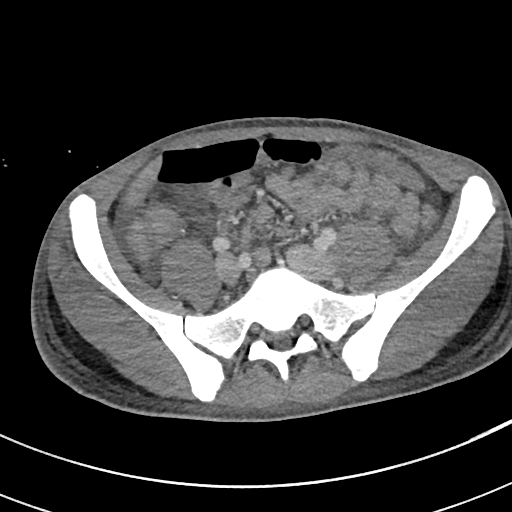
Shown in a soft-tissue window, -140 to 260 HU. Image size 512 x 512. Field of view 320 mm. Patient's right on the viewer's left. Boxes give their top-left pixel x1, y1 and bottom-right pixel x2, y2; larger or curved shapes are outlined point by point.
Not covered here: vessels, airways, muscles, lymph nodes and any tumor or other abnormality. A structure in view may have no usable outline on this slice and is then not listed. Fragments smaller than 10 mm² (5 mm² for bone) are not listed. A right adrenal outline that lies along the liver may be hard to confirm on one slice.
CT, axial slice, boy, 16 years old, contrast given.
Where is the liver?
Outline [156, 156, 159, 156, 159, 165, 153, 176, 153, 184, 143, 205, 136, 208, 126, 207, 122, 205, 122, 196, 132, 180, 141, 169]; x1=125 y1=216 x2=153 y2=261.
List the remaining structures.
Small intestine: outline [262, 203, 267, 203, 270, 205, 274, 211, 274, 215, 269, 221, 254, 225, 251, 228, 249, 243, 242, 249, 238, 244, 242, 226, 250, 212]; x1=253 y1=246 x2=271 y2=267; outline [337, 160, 363, 164, 404, 192, 410, 190, 418, 195, 418, 226, 413, 240, 399, 237, 374, 209, 347, 214, 335, 207, 309, 220, 302, 228, 297, 228, 293, 224, 296, 214, 265, 188, 265, 178, 271, 172, 285, 182, 296, 180, 308, 172, 325, 176]
Large intestine: x1=143 y1=206 x2=185 y2=244; outline [252, 136, 307, 139, 329, 146, 356, 144, 387, 150, 401, 156, 419, 172, 425, 181, 425, 189, 413, 189, 372, 169, 363, 161, 345, 158, 334, 159, 325, 173, 315, 171, 310, 163, 296, 165, 295, 174, 289, 179, 285, 179, 275, 167, 257, 168, 251, 173, 257, 182, 253, 194, 243, 206, 236, 208, 214, 205, 195, 184, 156, 183, 161, 152, 165, 149]; x1=421 y1=203 x2=438 y2=229
Bones: outline [471, 176, 478, 176, 487, 184, 494, 212, 477, 237, 397, 317, 381, 345, 377, 367, 364, 380, 354, 379, 342, 351, 372, 314, 355, 319, 333, 341, 315, 330, 312, 318, 302, 313, 289, 328, 278, 331, 253, 321, 230, 357, 219, 355, 191, 339, 194, 346, 221, 365, 223, 379, 214, 398, 209, 401, 203, 401, 193, 393, 182, 365, 155, 328, 85, 267, 74, 245, 69, 215, 70, 204, 75, 198, 81, 194, 91, 198, 95, 203, 103, 248, 121, 284, 145, 305, 181, 316, 183, 323, 188, 315, 210, 316, 224, 310, 243, 297, 261, 274, 281, 267, 327, 290, 348, 296, 372, 293, 377, 297, 405, 285, 429, 268, 444, 249, 456, 220, 462, 188]; outline [304, 333, 307, 334, 314, 341, 315, 347, 305, 352, 298, 352, 292, 354, 286, 360, 286, 379, 284, 379, 281, 376, 277, 366, 271, 361, 264, 358, 251, 360, 248, 357, 251, 345, 258, 340, 264, 342, 267, 347, 271, 350, 284, 352, 291, 350, 296, 345, 299, 337]
Skin surface: outline [257, 116, 330, 118, 354, 122, 465, 156, 482, 166, 510, 204, 510, 352, 468, 377, 433, 389, 278, 421, 203, 421, 140, 415, 90, 399, 60, 380, 38, 351, 30, 317, 31, 287, 38, 251, 58, 207, 82, 182, 148, 144, 195, 126]